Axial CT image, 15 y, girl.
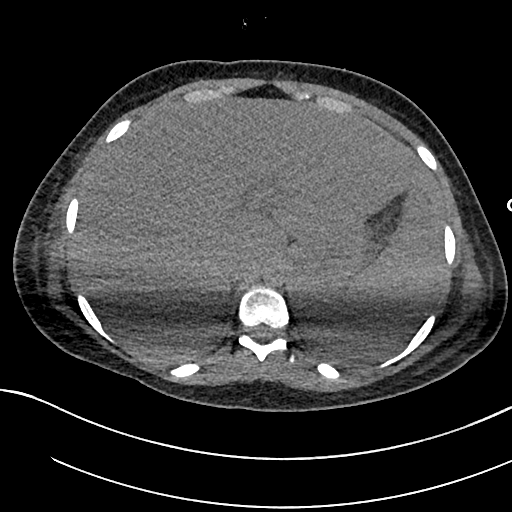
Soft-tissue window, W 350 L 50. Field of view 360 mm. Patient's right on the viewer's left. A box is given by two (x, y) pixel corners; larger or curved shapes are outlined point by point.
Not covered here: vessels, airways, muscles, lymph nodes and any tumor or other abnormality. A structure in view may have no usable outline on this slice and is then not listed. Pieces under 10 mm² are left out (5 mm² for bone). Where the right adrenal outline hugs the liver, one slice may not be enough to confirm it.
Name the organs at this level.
Spinal canal, liver, spleen and stomach.
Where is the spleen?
Outline (417, 189) (430, 205) (441, 237) (444, 272) (436, 302) (403, 347) (377, 366) (345, 369) (317, 360) (298, 331) (287, 272) (299, 268) (331, 283) (357, 278) (386, 248) (400, 224) (408, 191).
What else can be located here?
- Spinal canal: outline (259, 324) (267, 325) (274, 330) (273, 339) (266, 344) (260, 344) (256, 342) (250, 335) (250, 329)
- Liver: outline (221, 99) (302, 102) (324, 110) (350, 113) (370, 122) (405, 146) (432, 173) (445, 200) (447, 222) (442, 223) (423, 189) (407, 187) (358, 223) (333, 231) (292, 233) (280, 255) (235, 285) (221, 332) (208, 354) (178, 365) (150, 363) (131, 354) (108, 334) (90, 303) (76, 290) (71, 280) (68, 249) (76, 229) (80, 192) (101, 155) (138, 122) (174, 106)
- Stomach: outline (361, 224) (367, 224) (373, 230) (376, 254) (367, 268) (351, 279) (325, 280) (292, 264) (288, 259) (288, 245) (297, 234) (335, 233)
- Bones: outline (74, 199) (77, 201) (77, 213) (74, 227) (71, 231) (69, 231) (66, 225) (66, 215) (70, 203); outline (79, 296) (85, 299) (98, 320) (101, 329) (109, 338) (102, 335) (88, 321) (80, 307) (78, 301); outline (125, 121) (128, 122) (126, 130) (117, 138) (107, 141) (106, 138) (112, 128) (117, 124); outline (186, 364) (195, 364) (198, 367) (198, 369) (193, 373) (182, 377) (176, 376) (171, 372) (180, 366); outline (202, 89) (214, 91) (218, 90) (220, 94) (218, 97) (213, 97) (210, 99) (204, 98) (195, 101) (187, 101) (184, 98) (184, 96) (187, 93); outline (255, 290) (271, 290) (283, 299) (288, 317) (286, 323) (281, 326) (278, 325) (274, 327) (265, 321) (259, 320) (255, 324) (248, 325) (240, 318) (240, 304) (242, 298) (249, 292); outline (242, 336) (247, 336) (253, 342) (261, 346) (270, 344) (277, 339) (282, 339) (285, 341) (285, 348) (272, 350) (261, 361) (251, 349) (242, 345) (239, 342) (239, 339); (299, 92)-(308, 98); outline (322, 363) (332, 367) (338, 373) (337, 377) (328, 378) (323, 375) (318, 370) (318, 366); outline (324, 97) (333, 98) (346, 104) (349, 107) (349, 110) (340, 112) (329, 106) (323, 105) (320, 102) (320, 100); outline (432, 316) (433, 323) (426, 336) (419, 344) (399, 359) (383, 366) (382, 365) (384, 363) (398, 356) (407, 348) (422, 326); outline (419, 147) (425, 148) (433, 156) (436, 163) (435, 168) (432, 168) (427, 165) (421, 158) (418, 153); outline (447, 226) (451, 230) (455, 242) (454, 256) (450, 263) (448, 262) (445, 255) (444, 243) (444, 233)
- Skin surface: outline (184, 60) (287, 60) (332, 66) (378, 80) (416, 104) (443, 135) (463, 167) (493, 233) (509, 280) (510, 300) (503, 320) (488, 344) (452, 373) (390, 399) (323, 411) (265, 413) (209, 407) (169, 397) (129, 377) (81, 361) (45, 337) (22, 304) (12, 268) (20, 223) (36, 189) (82, 127) (115, 92) (155, 68)